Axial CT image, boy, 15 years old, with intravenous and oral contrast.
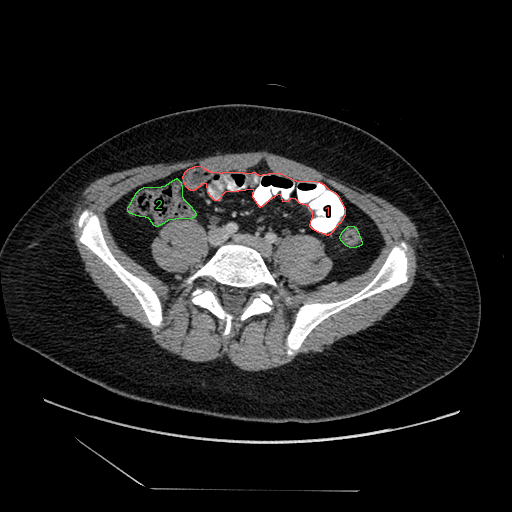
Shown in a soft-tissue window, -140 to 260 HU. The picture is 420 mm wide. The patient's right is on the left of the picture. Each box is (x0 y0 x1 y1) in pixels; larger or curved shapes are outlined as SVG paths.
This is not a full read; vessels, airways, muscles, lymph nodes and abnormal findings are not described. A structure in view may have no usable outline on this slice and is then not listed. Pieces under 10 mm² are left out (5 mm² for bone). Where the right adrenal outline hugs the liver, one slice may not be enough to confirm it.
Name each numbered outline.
1: small intestine
2: large intestine
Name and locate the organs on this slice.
| Structure | Location |
|---|---|
| Large intestine | outline M176 178L181 182L183 198L196 213L194 217L169 219L155 226L147 217L135 215L127 211V207L139 189L143 187L164 186Z; outline M347 226H354L357 229L362 241L361 245L356 247H349L340 240L339 236Z |
| Small intestine | outline M194 166H201L211 172H255L259 175L280 173L297 181H317L339 196L345 208V215L334 230L326 235L309 226L311 210L294 198L282 201L278 194L259 207L252 197L253 190L246 189L226 191L218 200H214L207 192L205 183L194 190L185 186L182 176L187 169Z |
| Bones | outline M86 211L88 213V218L92 216L97 218L105 244L114 259L126 271L145 282L156 295L161 309V320L158 325H154L150 322L142 305L131 289L98 255L80 241L86 222L84 221L81 226L78 223L81 215Z; outline M227 245L244 246L256 251L260 255L275 284L261 281L250 286H237L222 283L213 276L205 274L198 275L189 281L222 246Z; outline M196 290H200L202 293L205 291H210L214 295L223 311L231 317L230 328L228 333H224L227 324V318L225 316L223 318H220L207 308L199 304H196L192 301V299L195 297L193 293Z; outline M260 294L267 295L271 300V303L268 304L270 309L265 312L255 313L245 319H242L241 316L243 313L254 299L260 296Z; outline M395 247L403 250L407 260L405 274L407 279L403 283L364 297L330 314L308 333L297 349H292L288 345V336L303 306L310 303L339 302L357 294L374 279Z; (402 243 405 247) |
| Skin surface | outline M219 104L287 108L341 120L384 142L426 180L459 230L479 288V329L470 353L460 365L411 397L360 417L317 424L255 423L178 411L117 395L55 364L15 338L1 290L0 248L24 213L67 168L109 138L170 112Z |